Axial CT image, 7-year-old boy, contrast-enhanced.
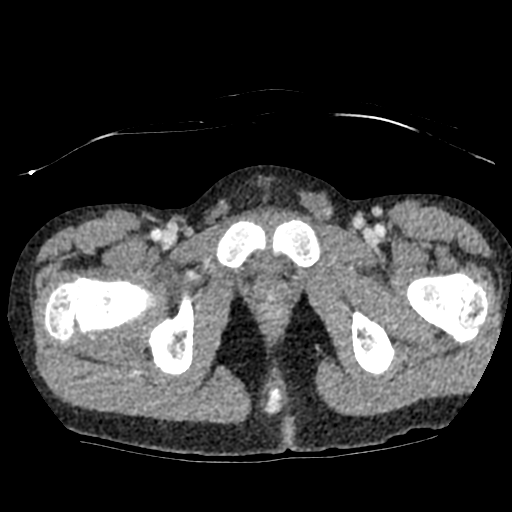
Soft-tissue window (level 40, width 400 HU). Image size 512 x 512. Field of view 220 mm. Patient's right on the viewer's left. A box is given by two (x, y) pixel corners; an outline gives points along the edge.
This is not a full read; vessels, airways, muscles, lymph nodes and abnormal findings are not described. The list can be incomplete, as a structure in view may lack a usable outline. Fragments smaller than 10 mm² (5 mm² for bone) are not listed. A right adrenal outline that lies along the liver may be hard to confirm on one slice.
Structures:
| Organ or tissue | Where |
|---|---|
| Urinary bladder | (250, 253)-(290, 278); about 1.5 cm² on this slice |
| Rectum | (264, 306)-(282, 331) |
| Prostate | (252, 281)-(287, 303); about 1.2 cm² on this slice |
| Right proximal femur | outline (82, 278) (101, 282) (129, 282) (151, 292) (155, 298) (155, 306) (116, 327) (91, 330) (86, 334) (77, 328) (65, 340) (56, 339) (46, 327) (47, 304) (60, 285); about 8.7 cm² on this slice |
| Left proximal femur | outline (454, 273) (476, 281) (486, 300) (486, 315) (479, 332) (472, 339) (464, 342) (456, 340) (442, 328) (425, 319) (412, 305) (407, 294) (408, 287) (419, 278) (444, 277); about 7.2 cm² on this slice |
| Other bones | (149, 298)-(194, 374); (217, 221)-(265, 267); (273, 220)-(319, 266); (351, 312)-(394, 373) |
| Outer skin contour | outline (261, 165) (282, 166) (307, 173) (355, 198) (410, 193) (448, 196) (475, 208) (510, 238) (511, 271) (507, 298) (510, 304) (487, 363) (465, 401) (448, 421) (438, 427) (376, 445) (243, 457) (155, 451) (94, 438) (69, 427) (34, 382) (10, 322) (10, 285) (27, 243) (40, 228) (64, 212) (113, 203) (164, 208) (181, 206) (225, 176) |